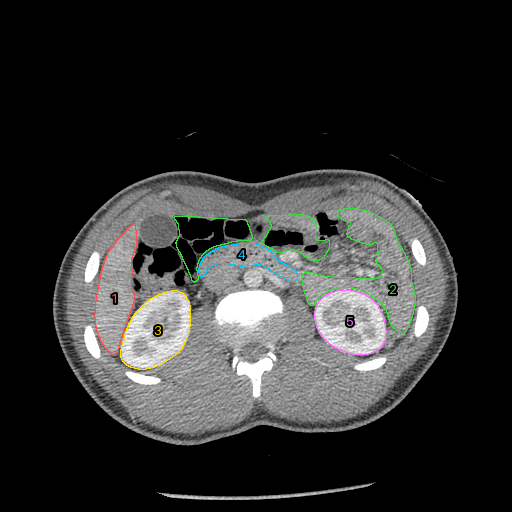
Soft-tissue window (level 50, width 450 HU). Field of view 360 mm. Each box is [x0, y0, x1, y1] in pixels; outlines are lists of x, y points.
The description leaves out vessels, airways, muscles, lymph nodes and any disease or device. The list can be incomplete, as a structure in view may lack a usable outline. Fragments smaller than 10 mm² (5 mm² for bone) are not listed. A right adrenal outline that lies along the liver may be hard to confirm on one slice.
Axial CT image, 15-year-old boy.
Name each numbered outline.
1: liver
2: small intestine
3: right kidney
4: duodenum
5: left kidney
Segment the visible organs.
Spinal canal: outline 249,342 257,342 263,347 264,353 261,357 255,360 248,360 244,359 241,356 241,348 246,343
Liver: outline 133,223 135,223 136,230 136,247 131,259 131,288 134,301 117,352 113,355 104,347 96,330 95,300 106,255 116,240
Gallbladder: outline 155,213 162,213 168,215 172,218 176,225 175,238 169,245 165,247 151,247 144,243 138,234 138,226 141,220 144,217
Duodenum: outline 238,243 255,243 267,248 278,260 296,271 297,279 295,281 289,281 260,264 240,266 229,263 218,263 210,267 202,276 199,275 199,264 206,254 215,248
Small intestine: outline 174,216 245,219 252,238 250,240 238,240 217,245 207,250 198,261 196,268 198,279 193,282 176,247 175,242 179,235 179,230; outline 290,214 302,214 314,220 316,224 315,237 318,240 329,240 329,248 324,257 319,260 311,260 296,250 290,249 276,252 262,243 263,238 271,226 265,216; outline 343,208 369,211 385,219 394,229 411,268 415,295 413,314 404,333 393,328 384,307 360,289 337,287 321,295 313,305 307,302 301,279 304,272 356,278 376,278 382,272 375,261 377,244 374,242 369,245 347,236 350,223 341,219 337,213
Large intestine: outline 140,244 153,250 173,246 179,254 189,279 187,289 185,291 177,288 165,289 138,303 134,293 132,277 134,272 133,259; outline 253,220 261,220 266,222 267,227 262,235 255,235 252,232 251,222; outline 319,211 328,212 337,219 341,230 338,236 332,238 322,238 318,236 318,222 316,219 316,213; outline 388,327 400,335 400,338 394,343 390,349 384,347 387,341
Right kidney: outline 171,290 182,292 190,305 190,326 182,348 154,367 138,369 126,365 120,357 120,349 132,316 150,298
Left kidney: outline 337,290 360,292 378,305 386,330 385,340 379,349 368,354 348,353 332,346 321,336 314,319 315,307 323,296
Bones: outline 88,326 92,329 99,347 98,357 95,357 89,352 84,341 84,332; outline 94,253 96,253 99,257 98,268 95,275 89,281 87,281 85,278 86,265 88,260; outline 127,372 134,372 147,376 153,376 157,378 158,381 156,383 151,384 138,383 129,378; outline 247,290 263,290 276,295 281,301 281,309 251,325 242,325 237,321 230,323 226,321 220,322 216,318 216,308 219,303 229,294; outline 269,353 273,354 274,356 272,366 269,370 265,371 262,374 259,394 257,396 254,396 252,393 251,380 245,374 239,375 237,373 236,368 233,364 234,358 237,358 241,362 253,364; outline 375,358 384,358 385,360 376,369 361,370 356,367 358,364; outline 415,240 418,241 423,248 425,254 425,261 423,263 420,263 415,258 412,252 412,243; outline 420,307 423,307 426,310 428,315 428,322 425,330 419,335 417,335 414,332 414,325 418,309
Skin surface: outline 323,169 368,172 402,188 420,204 449,250 457,279 455,316 443,347 413,388 379,418 342,431 310,433 268,424 204,443 175,445 137,433 111,417 89,395 71,369 58,340 52,309 56,279 64,256 90,217 127,186 165,172 193,171 241,182 262,182